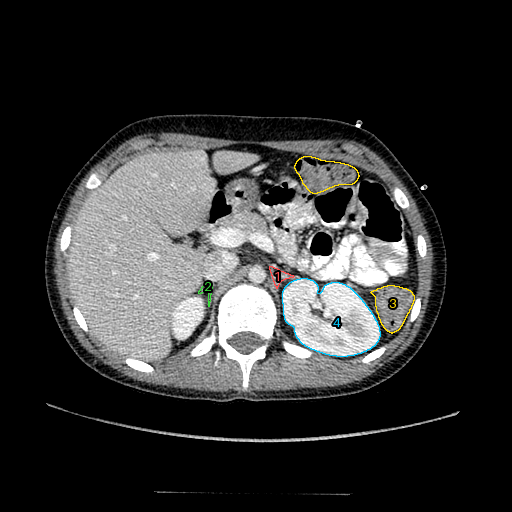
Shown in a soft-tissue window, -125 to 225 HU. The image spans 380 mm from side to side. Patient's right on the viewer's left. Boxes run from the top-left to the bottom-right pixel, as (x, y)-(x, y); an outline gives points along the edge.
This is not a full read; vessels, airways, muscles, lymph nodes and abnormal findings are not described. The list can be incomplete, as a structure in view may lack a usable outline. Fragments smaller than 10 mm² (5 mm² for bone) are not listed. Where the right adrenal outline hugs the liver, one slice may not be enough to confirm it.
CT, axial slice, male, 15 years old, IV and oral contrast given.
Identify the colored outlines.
1: left adrenal gland
2: right adrenal gland
3: large intestine
4: left kidney
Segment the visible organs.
Liver: outline (195, 149) (205, 153) (209, 174) (216, 184) (198, 226) (184, 235) (168, 236) (176, 243) (206, 254) (201, 283) (194, 291) (182, 296) (171, 309) (168, 319) (171, 348) (164, 359) (151, 363) (116, 357) (95, 340) (68, 292) (65, 258) (78, 206) (89, 192) (132, 158) (150, 152); outline (217, 150) (246, 152) (255, 154) (259, 157) (257, 160) (249, 165) (229, 173) (221, 174) (215, 169) (213, 165) (213, 154)
Right kidney: outline (191, 296) (197, 296) (203, 301) (204, 314) (201, 321) (194, 330) (186, 337) (179, 339) (173, 334) (171, 329) (172, 315) (177, 305) (185, 298)
Right adrenal gland: (198, 282)-(212, 306)
Duodenum: outline (220, 187) (223, 189) (224, 196) (228, 203) (235, 207) (238, 212) (230, 219) (218, 225) (210, 228) (202, 228) (200, 226) (206, 219) (210, 199) (212, 195)
Stomach: outline (241, 178) (251, 178) (258, 187) (258, 199) (256, 203) (248, 209) (242, 209) (238, 207) (226, 195) (227, 184) (232, 180)
Spinal canal: outline (241, 331) (253, 331) (258, 333) (262, 338) (262, 341) (257, 348) (247, 355) (239, 353) (230, 342) (231, 337) (235, 333)
Pancreas: outline (246, 212) (255, 213) (262, 218) (266, 226) (266, 230) (264, 233) (261, 233) (249, 227) (235, 226) (230, 224) (232, 220)
Small intestine: outline (281, 179) (294, 179) (312, 196) (339, 186) (355, 186) (363, 179) (383, 182) (403, 216) (409, 255) (408, 272) (402, 276) (391, 276) (383, 284) (363, 287) (344, 278) (313, 278) (284, 264) (276, 253) (268, 222) (257, 208) (262, 192)
Left adrenal gland: outline (269, 266) (272, 266) (294, 276) (282, 280) (276, 288)
Left kidney: outline (300, 278) (313, 280) (318, 286) (318, 293) (331, 282) (350, 287) (377, 321) (380, 336) (376, 344) (366, 351) (347, 356) (325, 354) (302, 344) (294, 328) (284, 319) (282, 303) (284, 287)
Large intestine: outline (303, 156) (311, 156) (321, 160) (348, 164) (357, 170) (359, 176) (352, 184) (339, 184) (323, 191) (312, 193) (302, 183) (294, 168) (296, 161); outline (387, 285) (406, 288) (414, 295) (413, 303) (402, 325) (398, 330) (392, 333) (387, 331) (381, 324) (376, 311) (375, 297) (370, 292)
Skeleton: outline (67, 227) (70, 228) (69, 243) (67, 247) (63, 250) (60, 247) (60, 241) (62, 234); (73, 307)-(87, 330); (87, 175)-(100, 188); outline (127, 359) (133, 359) (144, 362) (149, 365) (152, 368) (152, 370) (150, 372) (144, 372) (134, 369) (126, 363); outline (213, 334) (215, 340) (207, 352) (199, 356) (194, 356) (191, 354) (193, 349) (198, 344) (205, 338) (208, 338); (217, 353)-(219, 358); outline (240, 285) (265, 291) (273, 303) (276, 317) (273, 331) (268, 338) (249, 330) (242, 330) (226, 339) (230, 346) (244, 355) (265, 346) (265, 356) (252, 364) (246, 387) (243, 385) (240, 364) (226, 355) (226, 351) (219, 342) (218, 327) (218, 313) (222, 298) (232, 288); outline (285, 343) (293, 344) (304, 348) (309, 351) (310, 354) (308, 357) (305, 358) (296, 357) (286, 350) (284, 346); (362, 347)-(385, 362); (394, 189)-(408, 207); (410, 299)-(420, 320); (417, 236)-(426, 256)
Outer skin contour: outline (175, 114) (299, 116) (337, 120) (360, 125) (389, 149) (423, 191) (439, 224) (445, 249) (445, 287) (437, 317) (420, 348) (403, 367) (382, 383) (346, 397) (283, 403) (212, 403) (170, 399) (124, 387) (98, 374) (74, 352) (56, 322) (46, 288) (46, 247) (58, 204) (74, 177) (114, 134) (145, 118)